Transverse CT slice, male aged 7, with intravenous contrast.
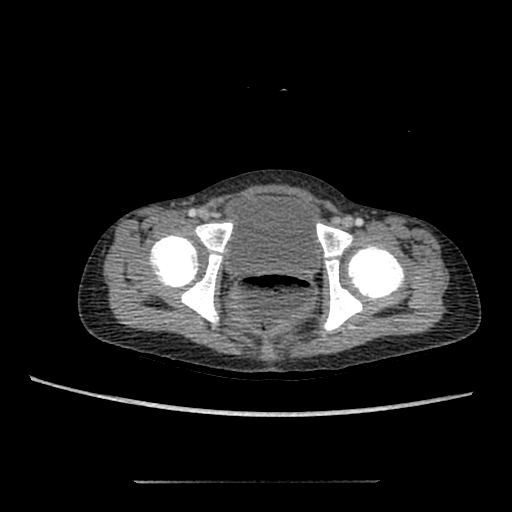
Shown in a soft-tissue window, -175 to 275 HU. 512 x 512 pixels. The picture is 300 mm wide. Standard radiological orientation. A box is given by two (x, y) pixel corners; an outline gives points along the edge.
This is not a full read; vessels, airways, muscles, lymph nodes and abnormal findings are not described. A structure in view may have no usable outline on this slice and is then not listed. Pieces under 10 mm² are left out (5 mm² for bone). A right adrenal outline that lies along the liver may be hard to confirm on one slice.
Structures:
| Structure | Location |
|---|---|
| Urinary bladder | outline (240, 197) (293, 197) (314, 203) (318, 207) (314, 224) (320, 252) (318, 269) (226, 271) (226, 249) (234, 224) (226, 218) (225, 207) (233, 198) |
| Rectum | outline (268, 271) (292, 272) (309, 278) (316, 286) (316, 297) (314, 308) (308, 316) (277, 335) (262, 338) (236, 329) (228, 319) (224, 301) (237, 278) (244, 274) |
| Right femoral head | outline (169, 236) (178, 236) (187, 240) (196, 253) (196, 271) (190, 281) (183, 285) (166, 285) (160, 282) (156, 277) (151, 263) (150, 253) (152, 247) (160, 239) |
| Left femoral head | outline (366, 247) (380, 247) (384, 249) (395, 258) (403, 270) (404, 278) (400, 286) (386, 295) (380, 297) (363, 295) (356, 288) (350, 277) (348, 267) (352, 257) (359, 250) |
| Other bones | outline (211, 254) (221, 256) (221, 260) (215, 275) (216, 277) (213, 290) (213, 307) (217, 316) (217, 320) (215, 322) (212, 322) (203, 317) (181, 300) (181, 295) (183, 293) (203, 279) (206, 274) (209, 257); outline (225, 222) (231, 223) (232, 228) (229, 237) (223, 247) (223, 251) (220, 252) (209, 249) (196, 233) (197, 227) (205, 224); outline (318, 223) (323, 224) (325, 226) (336, 228) (351, 236) (350, 243) (343, 249) (339, 255) (327, 257) (324, 256) (324, 249) (317, 235) (316, 225); outline (333, 259) (338, 261) (338, 281) (340, 286) (343, 289) (347, 290) (358, 300) (362, 305) (362, 308) (360, 311) (350, 316) (337, 327) (331, 330) (327, 330) (324, 325) (327, 321) (330, 309) (330, 286) (328, 271) (325, 262) (327, 260) (330, 261) |
| Skin surface | outline (268, 169) (309, 174) (359, 204) (413, 216) (438, 229) (461, 252) (473, 276) (480, 302) (480, 318) (475, 330) (449, 345) (341, 369) (234, 373) (125, 349) (94, 337) (86, 329) (78, 310) (78, 289) (86, 262) (109, 227) (142, 206) (192, 194) (232, 176) |